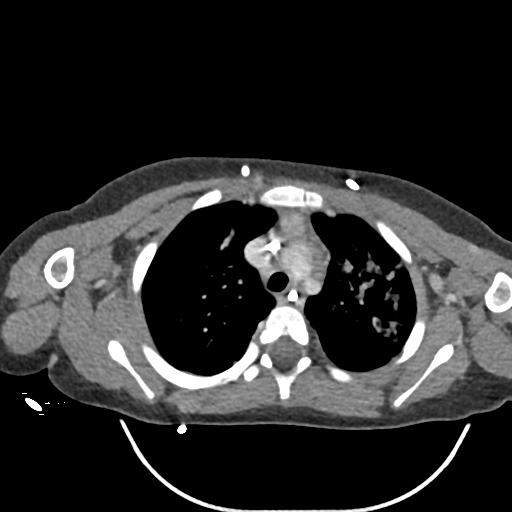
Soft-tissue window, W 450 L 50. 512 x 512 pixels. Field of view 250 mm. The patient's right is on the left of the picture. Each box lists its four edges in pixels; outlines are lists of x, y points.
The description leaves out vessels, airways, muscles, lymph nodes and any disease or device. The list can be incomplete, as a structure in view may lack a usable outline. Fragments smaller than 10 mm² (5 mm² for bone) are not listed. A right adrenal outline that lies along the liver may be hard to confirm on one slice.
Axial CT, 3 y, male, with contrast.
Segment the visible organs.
The spinal canal is at left=271, top=338, right=298, bottom=366. Right lung: outline (226, 202) (238, 202) (250, 208) (261, 206) (273, 211) (272, 224) (245, 243) (241, 256) (256, 272) (261, 288) (274, 302) (269, 312) (257, 322) (241, 356) (226, 369) (206, 375) (181, 369) (161, 353) (146, 320) (142, 287) (156, 253) (176, 227) (189, 214) with a hole (231, 225) (236, 235) (221, 251) (219, 244). The left lung is at outline (318, 213) (329, 218) (347, 214) (363, 220) (399, 258) (394, 268) (384, 275) (385, 279) (390, 281) (400, 268) (404, 268) (409, 276) (415, 297) (413, 325) (398, 352) (378, 367) (356, 371) (337, 365) (326, 354) (318, 332) (304, 311) (307, 300) (322, 290) (332, 259) (331, 251) (312, 222) (313, 215) with a hole (347, 259) (354, 267) (349, 274) (341, 270) with a hole (369, 260) (380, 266) (380, 275) (365, 271) with a hole (372, 277) (374, 285) (365, 292) (361, 304) (355, 296) (357, 286) (363, 279) with a hole (388, 289) (398, 295) (395, 309) (390, 300) (384, 299) with a hole (374, 316) (383, 326) (395, 321) (397, 333) (388, 338) (377, 332) (371, 322). Thymus: left=280, top=212, right=305, bottom=235. Esophagus at left=278, top=285, right=304, bottom=305. Skeleton: left=44, top=248, right=73, bottom=287; outline (112, 341) (116, 341) (122, 347) (130, 366) (151, 391) (151, 396) (148, 396) (146, 394) (134, 375) (126, 367) (116, 361) (110, 355) (108, 345); outline (150, 244) (153, 244) (155, 246) (155, 251) (139, 287) (136, 289) (134, 288) (133, 284) (134, 266) (140, 253) (145, 247); outline (252, 344) (257, 348) (257, 355) (252, 362) (252, 365) (257, 370) (254, 377) (246, 379) (241, 374) (234, 379) (222, 383) (195, 389) (182, 387) (163, 377) (150, 363) (144, 352) (145, 348) (149, 348) (173, 368) (192, 376) (205, 378) (215, 376) (229, 369) (244, 356); left=194, top=191, right=220, bottom=208; left=260, top=306, right=307, bottom=343; left=261, top=355, right=271, bottom=367; left=263, top=186, right=321, bottom=206; left=277, top=376, right=293, bottom=398; left=297, top=358, right=309, bottom=371; left=333, top=370, right=348, bottom=380; outline (380, 224) (386, 226) (405, 246) (410, 257) (408, 260) (402, 257) (386, 240) (379, 229); outline (446, 345) (450, 345) (453, 350) (449, 358) (433, 368) (399, 404) (396, 404) (397, 399) (408, 391) (423, 376) (429, 368) (437, 352) (443, 346); outline (418, 322) (422, 323) (423, 325) (423, 335) (419, 345) (408, 358) (402, 361) (401, 357) (406, 342) (415, 325); left=485, top=273, right=511, bottom=311. The outer skin contour is at outline (184, 156) (273, 158) (396, 176) (446, 198) (510, 238) (510, 403) (465, 421) (429, 421) (387, 429) (326, 429) (283, 424) (178, 423) (170, 426) (149, 423) (114, 409) (73, 399) (51, 381) (45, 369) (31, 375) (1, 372) (1, 247) (37, 220) (81, 202) (131, 170).